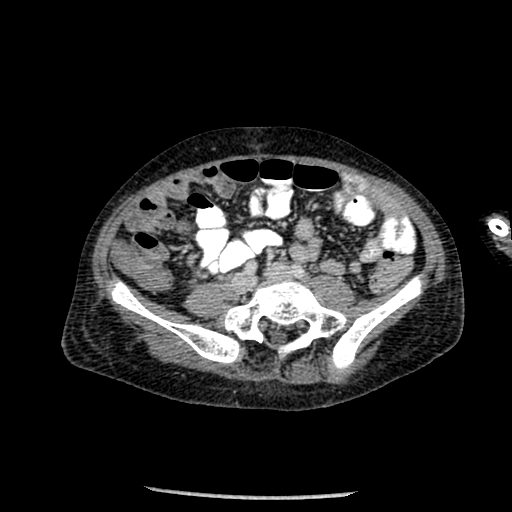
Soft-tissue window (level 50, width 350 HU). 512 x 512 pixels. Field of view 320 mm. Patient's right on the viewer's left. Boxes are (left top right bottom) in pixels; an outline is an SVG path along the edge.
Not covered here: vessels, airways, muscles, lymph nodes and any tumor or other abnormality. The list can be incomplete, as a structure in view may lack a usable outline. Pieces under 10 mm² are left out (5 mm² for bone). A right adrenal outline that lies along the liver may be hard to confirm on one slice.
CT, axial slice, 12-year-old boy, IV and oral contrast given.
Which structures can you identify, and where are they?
Large intestine at outline M135 231L147 232L153 235L165 251L164 262L171 283L163 292L153 293L145 289L119 272L110 259V249L114 239Z; outline M384 252H393L403 256L412 255L415 259L414 263L409 273L397 285L381 293H372L369 289V276L376 267V261L378 257Z. Small intestine: outline M252 157H280L331 166L374 180L386 188L409 215L417 237L415 253L385 249L365 262L355 274L325 273L316 263L294 260L288 254V247L297 237L295 227L301 216L314 224L316 236L323 240L317 258H331L347 264L358 259L365 242L378 234L382 214L379 212L369 225L354 226L335 212L330 191H298L291 203V213L285 219L252 217L248 208L250 195L257 186L265 185L259 180L238 186L228 199L206 186L199 188L226 214L230 240L256 227L275 230L285 240L281 246L268 247L225 274L196 277L194 274L201 260V250L187 236L168 230L158 233L143 229L128 231L123 227L122 218L128 204L153 184L196 166Z. Bones: outline M119 282L155 316L172 323L199 326L234 340L238 345L236 357L230 362L208 359L199 354L173 331L116 302L112 296V292Z; outline M284 282L303 286L322 307L340 313L345 318L341 328L326 336L314 338L303 347L288 351L283 348L300 338L310 328V323L306 319L280 323L262 315L257 321V328L263 337L260 342L255 339H242L234 330L226 328V316L230 309L249 303L260 288Z; outline M414 278H417L419 281V293L376 324L359 343L351 362L345 366L338 367L334 362L333 355L334 348L341 337L359 317L384 304Z; outline M494 218L500 219L508 227V232L505 235L500 236L490 229L488 223L490 220Z. Skin surface: outline M235 126H295L325 132L383 162L430 202L451 233L461 268L464 319L461 334L451 348L423 367L370 393L343 403L303 411L185 403L82 369L67 358L62 348V331L82 247L100 211L135 172L167 148L202 132Z; outline M491 211H500L510 218V269L501 265L494 258L484 244L478 230L480 219L486 213Z.